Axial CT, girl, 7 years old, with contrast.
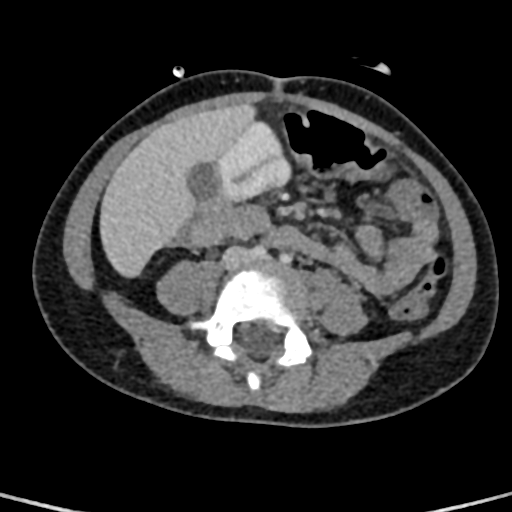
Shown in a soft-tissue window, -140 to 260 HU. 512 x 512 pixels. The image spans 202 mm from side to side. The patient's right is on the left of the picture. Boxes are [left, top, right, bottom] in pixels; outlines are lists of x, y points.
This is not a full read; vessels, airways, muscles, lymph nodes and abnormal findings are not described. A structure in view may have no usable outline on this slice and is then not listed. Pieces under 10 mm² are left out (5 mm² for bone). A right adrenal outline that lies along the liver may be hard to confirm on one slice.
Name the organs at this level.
Liver, gallbladder, small intestine and large intestine.
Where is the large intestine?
Outline 287,109 323,110 360,126 371,144 389,150 388,160 396,165 395,172 381,182 348,182 338,177 316,178 297,163 290,153 278,117 282,110; [364, 179, 439, 221]; outline 438,254 445,255 447,259 447,270 445,274 437,280 435,293 427,299 429,304 428,314 420,319 393,319 388,314 389,307 424,277 428,271 431,261.
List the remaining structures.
Liver: outline 237,105 253,107 252,121 219,156 199,159 185,171 184,186 193,204 192,211 136,274 121,274 105,253 100,231 104,194 119,165 142,140 162,126 195,114
Gallbladder: [186, 160, 219, 202]
Small intestine: outline 259,120 267,123 278,139 291,174 283,185 247,201 262,206 274,224 292,225 327,247 339,241 345,242 360,262 380,270 385,260 375,260 364,252 355,234 357,226 377,228 387,242 409,236 416,222 434,223 437,227 435,252 407,285 386,295 373,293 359,280 330,263 296,250 270,247 256,235 246,240 229,238 211,246 170,247 166,244 196,206 217,197 221,185 219,158
Skeleton: outline 243,271 257,272 275,282 275,291 282,307 305,336 311,351 302,363 288,366 278,362 286,351 284,341 290,328 270,318 256,317 237,321 232,326 229,347 235,356 233,359 216,355 216,348 207,340 208,331 203,327 193,326 212,317 226,285; [248, 373, 259, 389]
Outer skin contour: outline 210,70 249,70 279,78 323,76 358,84 378,94 404,114 463,177 489,226 497,258 499,301 495,325 485,351 456,385 425,405 379,421 325,429 276,427 200,419 139,401 85,373 60,348 46,328 32,293 34,248 54,197 82,155 119,118 160,88 184,76